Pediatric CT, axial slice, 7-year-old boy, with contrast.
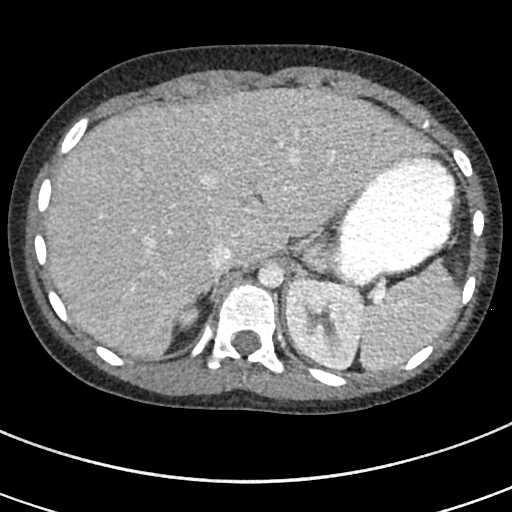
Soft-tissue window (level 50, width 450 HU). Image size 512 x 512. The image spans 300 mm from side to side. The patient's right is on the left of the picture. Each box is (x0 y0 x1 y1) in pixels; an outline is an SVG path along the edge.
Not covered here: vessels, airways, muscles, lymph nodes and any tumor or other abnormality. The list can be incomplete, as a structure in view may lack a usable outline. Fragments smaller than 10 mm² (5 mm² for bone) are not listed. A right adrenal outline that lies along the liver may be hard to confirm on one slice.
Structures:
Liver at outline M262 88L318 89L368 102L410 125L438 151L407 152L391 158L362 184L336 215L313 232L291 237L278 249L239 267L217 269L193 299L174 315L171 342L162 355L132 358L109 350L71 316L50 271L47 216L54 182L64 160L94 126L121 111L145 104L197 102Z. Right kidney: (177 306 199 330). Right adrenal: (198 272 220 303). Vertebral canal at (232 330 260 354). Left kidney at outline M298 279L337 282L360 293L363 307L357 348L347 368L333 369L322 365L303 353L294 342L286 320V295L290 285Z. Left adrenal at (292 261 320 277). The pancreas is at (300 235 331 274). The stomach is at outline M420 154L440 157L457 182V206L448 242L411 271L381 275L363 289L340 280L333 272L332 252L342 214L366 183L385 166L400 157Z. The spleen is at outline M434 260L443 265L461 290L451 319L431 341L404 361L378 371H367L360 361L366 309L379 303L392 286L419 273Z. Bone: (34 235 46 263); (38 180 51 211); (49 292 66 320); outline M83 119L87 121L81 137L74 146L66 152H63L61 150L62 143L66 135L79 121Z; (96 347 122 365); (193 326 211 355); outline M247 284L264 290L273 303L275 327L271 340L275 357L282 366L280 372L270 369L259 361L248 359V356L262 345L259 335L252 329H240L232 334L230 344L239 354L238 358L227 355L217 360L218 367L211 368L208 365L214 360L213 350L222 306L234 288Z; outline M310 369H318L332 373L342 378L345 382L337 386L325 384L315 378L311 374Z; outline M428 346L432 347V350L428 356L415 367L411 369H406L405 366L410 358L420 350Z; (423 121 427 127); (454 150 471 175); (462 277 475 303); (473 211 483 235). Body surface (skin): outline M219 44H319L352 48L389 58L431 82L456 107L477 136L493 168L501 199L503 231L497 278L487 311L475 335L460 356L428 386L367 409L325 415L167 407L120 397L81 381L61 366L34 334L16 291L7 236L14 179L31 141L72 94L108 68L161 50Z.